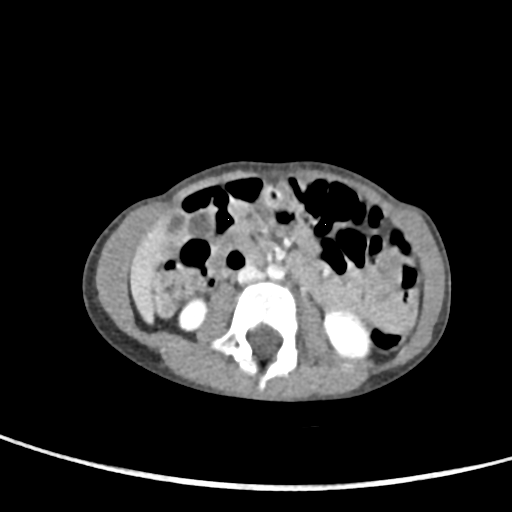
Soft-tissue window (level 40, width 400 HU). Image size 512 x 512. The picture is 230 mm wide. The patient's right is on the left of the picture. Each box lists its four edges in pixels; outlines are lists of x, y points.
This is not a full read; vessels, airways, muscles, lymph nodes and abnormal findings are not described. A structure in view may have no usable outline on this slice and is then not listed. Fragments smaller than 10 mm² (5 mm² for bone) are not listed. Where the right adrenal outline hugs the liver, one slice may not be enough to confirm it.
Pediatric CT, axial slice, female aged 4, contrast given.
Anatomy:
- Liver: outline (165, 216) (166, 220) (153, 262) (150, 285) (153, 322) (148, 324) (143, 319) (135, 303) (130, 282) (130, 271) (145, 232) (156, 221); area 3.9 cm²
- Large bowel: outline (187, 238) (206, 239) (211, 243) (212, 250) (208, 265) (218, 279) (217, 284) (211, 290) (193, 295) (179, 307) (173, 316) (160, 317) (155, 311) (153, 296) (156, 265) (174, 257) (182, 242); left=224, top=248, right=246, bottom=270; outline (288, 174) (327, 176) (353, 186) (378, 204) (401, 228) (411, 243) (412, 255) (398, 253) (378, 233) (351, 225) (341, 227) (323, 238) (314, 234) (307, 222) (293, 209) (256, 209) (255, 204) (260, 200) (267, 183); outline (380, 324) (393, 324) (406, 328) (408, 330) (407, 339) (400, 347) (394, 351) (388, 353) (380, 353) (372, 342) (370, 331) (372, 327); area 21.3 cm²
- Small bowel: outline (250, 175) (260, 175) (264, 179) (261, 193) (252, 205) (256, 211) (291, 210) (304, 221) (313, 236) (322, 240) (350, 227) (379, 236) (394, 253) (413, 258) (419, 276) (418, 310) (413, 327) (388, 321) (368, 325) (347, 308) (319, 306) (287, 268) (286, 256) (293, 242) (289, 237) (285, 236) (281, 242) (268, 248) (263, 267) (254, 265) (240, 246) (230, 246) (222, 255) (222, 263) (230, 276) (226, 280) (220, 278) (210, 265) (214, 250) (211, 240) (214, 217) (209, 208) (192, 212) (185, 220) (186, 235) (175, 252) (156, 260) (170, 213) (186, 195) (210, 184); area 33.2 cm²
- Right kidney: outline (196, 297) (202, 298) (205, 302) (207, 309) (205, 317) (197, 329) (192, 331) (185, 331) (179, 326) (178, 316) (182, 308) (189, 301); area 1.5 cm²
- Gallbladder: outline (203, 210) (207, 210) (211, 215) (212, 232) (205, 237) (189, 234) (186, 230) (186, 224) (188, 219) (193, 214); area 1.2 cm²
- Left kidney: outline (332, 310) (346, 310) (355, 314) (362, 321) (367, 329) (370, 339) (368, 354) (360, 358) (350, 358) (339, 354) (335, 350) (324, 327) (325, 317); area 3.5 cm²
- Bone: outline (258, 284) (278, 285) (288, 290) (295, 305) (297, 326) (294, 334) (295, 366) (286, 374) (267, 379) (263, 387) (260, 387) (262, 378) (277, 360) (277, 354) (283, 344) (284, 339) (275, 328) (260, 321) (245, 332) (245, 339) (251, 348) (251, 361) (255, 366) (253, 373) (244, 370) (231, 353) (213, 346) (217, 339) (229, 331) (238, 299) (243, 291)
- Body surface (skin): outline (289, 161) (319, 162) (356, 174) (418, 207) (435, 225) (449, 265) (450, 304) (441, 336) (418, 364) (386, 385) (346, 399) (297, 403) (258, 401) (215, 395) (165, 379) (137, 365) (104, 339) (86, 309) (83, 274) (96, 240) (121, 212) (214, 166) (236, 162)